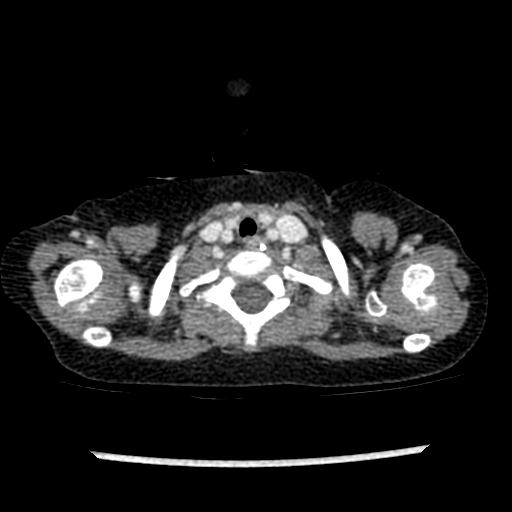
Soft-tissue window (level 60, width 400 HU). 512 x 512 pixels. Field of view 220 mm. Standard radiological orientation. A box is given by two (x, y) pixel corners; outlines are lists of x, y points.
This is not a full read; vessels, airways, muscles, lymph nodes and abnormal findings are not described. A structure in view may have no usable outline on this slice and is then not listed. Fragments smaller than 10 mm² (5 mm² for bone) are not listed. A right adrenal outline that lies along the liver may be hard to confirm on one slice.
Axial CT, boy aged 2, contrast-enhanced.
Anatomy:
The vertebral canal is at (236, 284)-(266, 310). The esophagus is at (248, 237)-(269, 250). The bone is at (54, 260)-(102, 305); (83, 328)-(110, 345); (129, 286)-(139, 301); outline (172, 259) (176, 265) (168, 297) (160, 312) (157, 315) (153, 315) (150, 313) (150, 304) (154, 284) (165, 265); outline (216, 269) (219, 271) (219, 273) (215, 279) (196, 285) (187, 295) (182, 295) (180, 293) (180, 290) (192, 280) (195, 280) (200, 276); outline (273, 274) (280, 277) (284, 288) (282, 297) (287, 298) (289, 304) (260, 326) (255, 334) (254, 344) (246, 342) (247, 333) (245, 328) (226, 310) (221, 309) (217, 304) (208, 302) (201, 296) (197, 297) (217, 285) (225, 277) (230, 277) (235, 283) (230, 291) (230, 295) (236, 305) (247, 314) (256, 314) (261, 312) (274, 298) (274, 294) (264, 283) (264, 281); (228, 251)-(270, 276); outline (286, 266) (299, 272) (320, 278) (330, 284) (331, 290) (328, 293) (323, 294) (316, 291) (306, 283) (301, 281) (295, 281) (285, 277) (283, 270); outline (324, 239) (329, 240) (339, 250) (345, 262) (347, 269) (348, 284) (347, 294) (342, 290) (326, 255) (323, 246); (366, 292)-(386, 316); (402, 264)-(435, 310); (404, 334)-(429, 351). Body surface (skin): outline (250, 165) (298, 172) (328, 185) (357, 180) (377, 182) (444, 220) (481, 271) (487, 287) (485, 320) (469, 351) (440, 373) (381, 385) (189, 388) (110, 384) (86, 379) (67, 369) (39, 329) (1, 293) (1, 246) (19, 232) (93, 199) (161, 180) (206, 176).